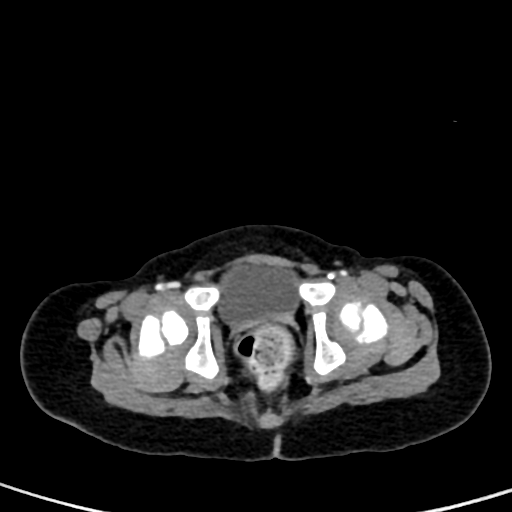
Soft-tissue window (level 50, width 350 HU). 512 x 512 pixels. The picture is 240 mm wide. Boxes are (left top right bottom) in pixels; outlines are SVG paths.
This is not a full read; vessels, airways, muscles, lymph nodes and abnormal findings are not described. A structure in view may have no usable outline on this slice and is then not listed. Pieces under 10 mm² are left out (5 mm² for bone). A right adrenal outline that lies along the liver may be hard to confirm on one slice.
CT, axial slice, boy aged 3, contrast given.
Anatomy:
- Head of the right femur: (138 311 188 357)
- Bladder: outline M241 264L280 268L296 274L298 302L295 310L287 316H275L244 323L230 324L224 321L219 312L222 279L230 270Z
- Rectum: outline M265 322H274L284 327L290 333L295 344V361L285 374L283 384L271 394H264L259 390L232 349L235 342L244 333Z
- Head of the left femur: (339 301 387 343)
- Remaining bones: (185 287 218 310); outline M198 317H207L209 319V342L218 367L216 374L211 378H207L199 373L186 368V356L198 339V325L196 321Z; (300 283 334 305); outline M320 312H323L325 314V332L328 340L330 342H335L341 348L345 355V359L342 363L325 374H320L314 367L317 342L313 317L314 314Z
- Body surface (skin): outline M251 224L297 228L373 256H418L447 271L470 299L489 345L490 379L475 411L451 431L396 451L311 461L231 462L145 455L123 450L59 421L34 401L22 376L20 344L30 315L44 297L69 284L127 276L160 254L221 230Z